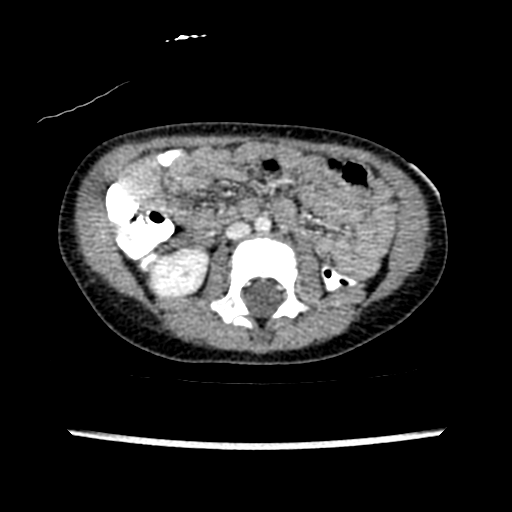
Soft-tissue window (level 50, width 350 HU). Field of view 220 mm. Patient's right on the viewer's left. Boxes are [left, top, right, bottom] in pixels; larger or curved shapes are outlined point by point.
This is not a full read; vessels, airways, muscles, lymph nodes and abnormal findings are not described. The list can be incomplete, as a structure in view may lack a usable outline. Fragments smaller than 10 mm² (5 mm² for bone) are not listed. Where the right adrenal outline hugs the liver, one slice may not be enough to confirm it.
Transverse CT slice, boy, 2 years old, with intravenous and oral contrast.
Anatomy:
The large intestine is at outline 116,182 126,196 139,206 136,210 140,214 143,214 147,209 158,210 168,216 174,226 174,230 169,237 158,242 149,252 138,259 131,258 115,240 118,234 123,234 132,241 136,241 138,237 135,234 125,232 119,222 111,221 108,218 106,193 109,187; [140, 254, 155, 271]; [157, 148, 183, 166]; outline 320,261 323,261 337,270 351,276 357,281 357,283 351,286 342,286 332,291 326,291 322,284. Small intestine: outline 259,141 297,148 307,155 325,154 356,160 369,166 384,180 394,197 395,226 387,255 374,274 359,281 322,259 308,239 276,231 272,217 265,212 252,220 229,221 211,247 191,243 158,253 159,247 181,233 183,228 156,207 147,206 142,210 119,181 123,168 153,152 158,164 167,168 177,157 202,146 231,150 240,144. The right kidney is at [149, 245, 208, 297]. Spinal canal: [261, 287, 280, 308]. The bones are at outline 256,238 275,240 291,249 297,271 293,283 293,294 305,309 300,310 293,317 286,315 274,317 278,308 287,299 287,291 273,277 255,276 241,287 239,295 248,312 243,317 251,326 235,325 232,321 227,323 216,310 212,309 211,304 224,298 229,291 232,257 236,248 244,241. Skin surface at outline 202,121 293,124 338,130 378,143 408,160 431,181 445,215 446,259 433,290 409,316 385,333 340,355 310,363 278,366 186,363 152,354 120,337 94,311 63,261 58,221 66,187 82,159 97,145 114,136 153,126.